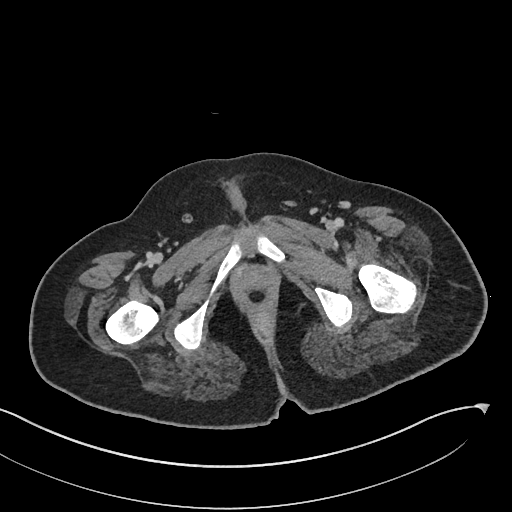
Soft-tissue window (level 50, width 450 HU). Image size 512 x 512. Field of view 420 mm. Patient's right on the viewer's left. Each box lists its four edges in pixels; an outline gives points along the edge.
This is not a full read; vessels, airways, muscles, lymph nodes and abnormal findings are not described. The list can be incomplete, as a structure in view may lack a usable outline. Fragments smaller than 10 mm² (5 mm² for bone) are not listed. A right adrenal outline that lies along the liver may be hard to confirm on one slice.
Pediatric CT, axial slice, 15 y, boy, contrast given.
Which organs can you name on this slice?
Right proximal femur and left proximal femur.
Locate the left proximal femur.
At left=358, top=264, right=416, bottom=313; 13.4 cm².
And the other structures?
- Right proximal femur: left=105, top=301, right=159, bottom=344; 10.9 cm²
- Other bones: outline (206, 301) (207, 305) (203, 318) (201, 330) (202, 332) (199, 344) (197, 347) (193, 349) (188, 349) (184, 347) (175, 338) (174, 330) (179, 324) (196, 312); outline (236, 244) (240, 252) (238, 260) (229, 269) (212, 291) (212, 287) (224, 258) (227, 255) (230, 248); outline (261, 237) (267, 238) (283, 253) (284, 257) (280, 261) (272, 259) (259, 250) (258, 239); left=315, top=288, right=351, bottom=326
- Skin surface: outline (261, 152) (292, 156) (346, 178) (387, 186) (435, 209) (463, 243) (485, 288) (487, 309) (472, 343) (441, 365) (366, 399) (316, 413) (305, 411) (294, 403) (286, 403) (271, 421) (240, 429) (179, 427) (121, 415) (88, 405) (46, 382) (32, 361) (28, 330) (34, 295) (52, 263) (89, 233) (125, 217) (152, 185) (169, 172) (201, 160) (235, 158)